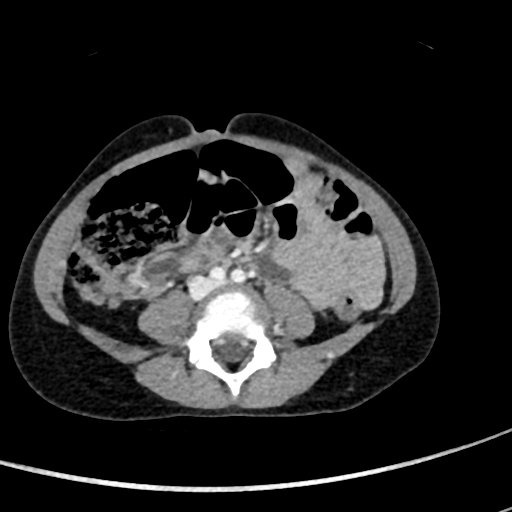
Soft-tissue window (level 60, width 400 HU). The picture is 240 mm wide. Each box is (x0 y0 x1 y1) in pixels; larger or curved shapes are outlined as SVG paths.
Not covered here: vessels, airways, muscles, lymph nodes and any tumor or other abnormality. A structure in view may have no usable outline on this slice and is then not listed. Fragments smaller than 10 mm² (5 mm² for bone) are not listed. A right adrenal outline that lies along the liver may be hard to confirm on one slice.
Axial CT, 5 y, girl, contrast given.
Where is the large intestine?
Outline M183 149L193 150L198 159L197 182L187 213L184 238L144 256L126 272L118 306L109 308L85 301L67 273L70 243L84 207L112 175Z; (335 290 361 323).
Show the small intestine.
At (122 278 136 298); outline M216 138L237 140L299 160L340 180L358 196L373 220L385 257L384 292L378 306L365 310L362 296L356 290L346 288L339 293L332 307H313L286 284L263 278L254 262L270 246L273 238V219L267 210L259 213L251 236L237 241L223 259L199 272L178 275L163 284L149 283L143 277L142 269L149 257L186 238L188 217L200 174L198 149L204 142Z.
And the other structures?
- Bones: outline M233 293H240L249 301L252 318L262 327L274 353L272 362L267 367L251 373L241 383L236 394L223 379L199 368L191 361L188 345L209 304L224 294Z with a hole M226 330L239 331L256 342L252 359L241 371L234 374L225 372L214 361L209 346L212 338Z
- Skin surface: outline M249 112L280 116L315 133L377 181L408 214L428 250L439 291V324L427 355L415 368L373 398L336 413L293 417L95 421L71 415L46 401L19 371L8 332L11 297L20 263L44 217L91 160L110 141L135 124L157 116L174 115L201 128L214 130Z